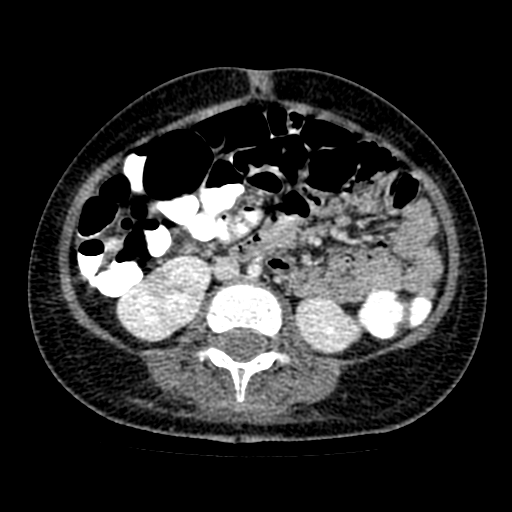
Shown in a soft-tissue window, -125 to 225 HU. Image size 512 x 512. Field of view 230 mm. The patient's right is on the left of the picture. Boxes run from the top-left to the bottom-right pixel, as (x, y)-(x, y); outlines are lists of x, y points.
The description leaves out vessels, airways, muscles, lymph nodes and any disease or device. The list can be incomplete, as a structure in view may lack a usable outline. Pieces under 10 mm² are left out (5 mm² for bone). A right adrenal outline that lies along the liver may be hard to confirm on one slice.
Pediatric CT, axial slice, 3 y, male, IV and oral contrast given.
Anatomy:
[{"structure": "small intestine", "location": ["outline (256, 101) (294, 106) (349, 126) (383, 144) (415, 175) (437, 220) (434, 241) (443, 262) (439, 286) (431, 297) (423, 294) (405, 297) (390, 287) (381, 287) (370, 291) (357, 305) (344, 305) (315, 295) (291, 299) (276, 286) (259, 259) (244, 262) (227, 254) (169, 254) (180, 233) (199, 243) (209, 242) (218, 234) (216, 218) (202, 209) (199, 199) (200, 188) (214, 164) (216, 153) (192, 126) (226, 108)"]},
{"structure": "large intestine", "location": ["outline (176, 128) (193, 131) (214, 153) (209, 170) (192, 195) (199, 201) (199, 210) (213, 218) (216, 233) (210, 240) (200, 241) (190, 234) (186, 224) (178, 224) (158, 210) (172, 237) (168, 251) (147, 262) (139, 282) (117, 297) (108, 297) (84, 277) (76, 260) (75, 234) (80, 209) (96, 183) (126, 155) (141, 144) (151, 145) (160, 134)", "outline (383, 289) (395, 292) (401, 300) (423, 296) (432, 303) (432, 307) (424, 321) (418, 326) (411, 329) (402, 329) (389, 339) (378, 338) (366, 329) (358, 318) (357, 313) (361, 304) (371, 293)"]},
{"structure": "right kidney", "location": ["outline (183, 255) (205, 259) (211, 270) (211, 280) (194, 317) (170, 335) (156, 341) (146, 341) (132, 335) (118, 318) (118, 300) (155, 268)"]},
{"structure": "left kidney", "location": ["outline (308, 297) (327, 298) (341, 307) (360, 325) (362, 333) (359, 338) (334, 353) (326, 353) (310, 346) (302, 337) (295, 321) (298, 303)"]},
{"structure": "bones", "location": ["outline (210, 348) (217, 349) (235, 362) (240, 363) (251, 361) (260, 354) (269, 352) (285, 354) (290, 356) (292, 361) (287, 364) (282, 364) (275, 359) (269, 367) (254, 372) (249, 377) (245, 385) (243, 399) (239, 401) (231, 372) (225, 367) (217, 366) (206, 354) (202, 357) (202, 359) (197, 355) (199, 351) (205, 352)", "outline (236, 285) (247, 289) (260, 288) (275, 298) (280, 310) (281, 323) (273, 335) (240, 325) (217, 332) (209, 325) (207, 316) (214, 298) (223, 289)"]},
{"structure": "skin surface", "location": ["outline (216, 67) (306, 68) (351, 80) (382, 97) (417, 124) (441, 150) (459, 177) (475, 212) (483, 241) (487, 274) (485, 316) (473, 356) (456, 385) (437, 405) (411, 423) (384, 433) (301, 442) (226, 444) (166, 436) (128, 427) (96, 413) (75, 398) (44, 361) (30, 322) (28, 265) (36, 229) (54, 187) (86, 142) (129, 103) (168, 80)"]}]